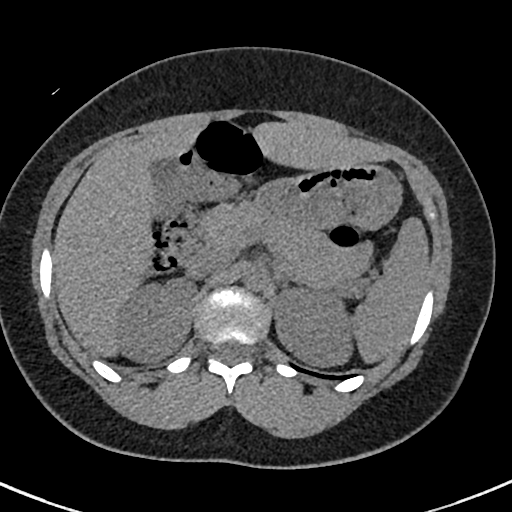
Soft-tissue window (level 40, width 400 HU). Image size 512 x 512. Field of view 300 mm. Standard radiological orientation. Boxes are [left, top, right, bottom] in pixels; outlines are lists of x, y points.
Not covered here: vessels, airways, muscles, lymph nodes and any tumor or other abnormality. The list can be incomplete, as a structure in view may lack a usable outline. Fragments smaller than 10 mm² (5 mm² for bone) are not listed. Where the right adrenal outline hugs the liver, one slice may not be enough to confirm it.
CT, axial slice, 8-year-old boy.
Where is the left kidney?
Outline 288,288 313,289 336,294 341,298 352,338 351,354 347,361 328,367 310,365 298,359 282,344 275,330 273,303.
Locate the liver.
Outline 200,124 204,127 187,147 161,154 147,166 151,214 145,271 117,308 114,320 116,353 102,355 89,351 72,334 58,300 54,244 60,221 87,170 108,149 132,136; outline 272,121 310,125 366,140 382,149 387,157 317,168 285,163 266,154 254,133 254,129 259,124.
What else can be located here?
- Spinal canal: [215, 342, 247, 365]
- Gallbladder: [149, 155, 178, 180]
- Spleen: outline 411,216 420,218 425,229 428,249 425,291 403,338 382,358 368,363 360,353 351,316 372,292 396,245 402,223
- Stomach: outline 354,164 383,166 396,176 402,187 397,211 375,229 365,229 348,221 326,227 298,223 274,213 256,200 259,189 272,180
- Pancreas: outline 229,204 258,206 291,224 321,233 336,248 350,249 369,241 372,244 371,255 358,275 336,286 322,289 297,283 280,268 263,241 229,248 206,232 202,223 206,212
- Duodenum: outline 198,230 202,231 210,244 208,247 198,253 187,266 182,267 181,260 184,251
- Small intestine: outline 190,148 206,170 235,180 251,177 255,182 252,185 242,187 233,196 225,199 215,201 188,200 175,212 156,220 151,184 165,182 176,177 181,167 176,155
- Large intestine: outline 189,203 197,204 201,208 202,215 198,226 181,250 178,270 168,275 148,277 147,271 150,262 152,227 175,215; outline 218,119 231,120 251,133 264,156 264,162 258,171 247,176 227,175 210,169 201,161 193,148 196,137 210,122; [328, 224, 360, 247]
- Right kidney: outline 177,278 188,278 197,285 190,329 185,341 176,351 155,363 141,363 129,358 121,350 119,343 118,316 123,305 142,285 154,281 162,284
- Bones: [40, 252, 51, 294]; [94, 362, 119, 381]; [169, 358, 189, 372]; outline 213,360 230,368 245,362 250,365 251,369 246,373 240,374 235,379 232,388 229,390 224,378 220,374 210,370 210,363; [212, 289, 251, 307]; [216, 325, 251, 343]; [277, 364, 295, 376]; [337, 376, 362, 391]; outline 429,294 431,295 431,314 429,322 419,338 413,341 412,335 420,310 426,296
- Skin surface: outline 231,46 265,46 321,54 359,66 398,86 424,106 449,134 471,170 487,207 495,245 493,294 467,372 452,399 430,423 401,443 374,455 322,467 264,469 229,463 162,461 116,453 79,437 43,406 1,337 1,201 23,167 77,109 117,80 170,56